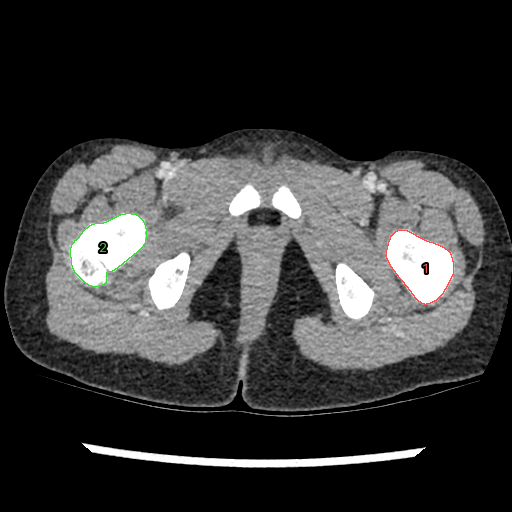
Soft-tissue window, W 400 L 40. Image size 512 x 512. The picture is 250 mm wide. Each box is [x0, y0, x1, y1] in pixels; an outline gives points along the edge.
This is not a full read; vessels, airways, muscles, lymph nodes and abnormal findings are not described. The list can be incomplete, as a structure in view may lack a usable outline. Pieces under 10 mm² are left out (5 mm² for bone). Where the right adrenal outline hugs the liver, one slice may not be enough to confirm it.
CT, axial slice, 4-year-old girl, contrast-enhanced.
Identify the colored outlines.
1: left proximal femur
2: right proximal femur
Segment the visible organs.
[{"structure": "right proximal femur", "location": ["outline 125,213 136,214 143,220 146,228 145,243 121,265 108,271 104,284 88,285 72,268 71,244 89,225 105,222"]},
{"structure": "left proximal femur", "location": ["outline 397,230 407,230 450,252 453,261 453,274 443,293 436,300 426,304 418,301 390,266 386,258 386,249 390,236"]},
{"structure": "other bones", "location": ["[148, 253, 190, 309]", "[229, 185, 260, 215]", "[272, 186, 301, 218]", "[335, 263, 374, 319]"]},
{"structure": "skin surface", "location": ["outline 255,128 296,132 357,159 405,150 439,154 466,165 485,182 510,225 510,301 491,353 478,373 461,381 352,407 277,412 243,403 181,407 134,399 90,387 50,371 21,350 4,307 1,286 26,204 43,173 60,155 78,144 101,138 185,147 237,130"]}]